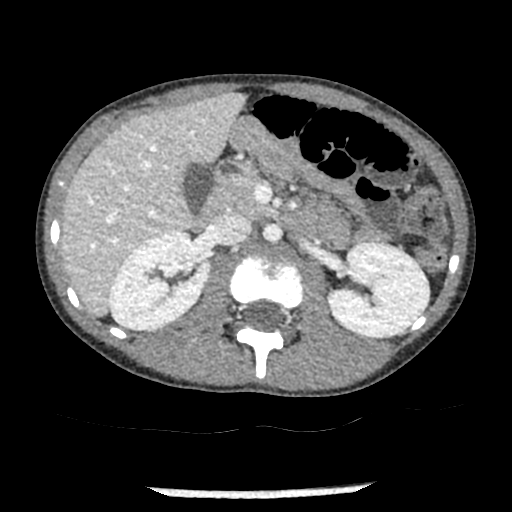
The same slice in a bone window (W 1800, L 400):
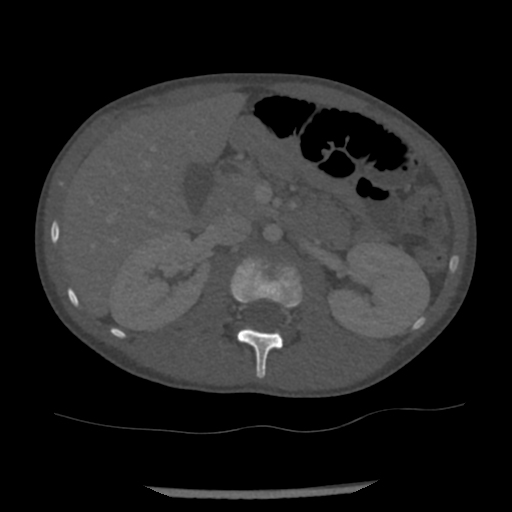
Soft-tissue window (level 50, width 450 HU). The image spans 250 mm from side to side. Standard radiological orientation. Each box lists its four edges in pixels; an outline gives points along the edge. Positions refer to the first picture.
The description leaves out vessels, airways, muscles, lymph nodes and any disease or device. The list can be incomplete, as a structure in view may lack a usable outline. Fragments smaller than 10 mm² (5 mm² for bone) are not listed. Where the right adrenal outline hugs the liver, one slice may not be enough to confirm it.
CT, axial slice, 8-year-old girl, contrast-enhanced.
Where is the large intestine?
Outline (418, 184) (429, 184) (436, 187) (445, 202) (452, 239) (447, 266) (441, 273) (427, 271) (416, 257) (416, 248) (427, 247) (428, 241) (421, 235) (402, 233) (401, 231) (402, 203) (415, 191) (415, 186).
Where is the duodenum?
Outline (227, 159) (233, 159) (247, 164) (254, 170) (254, 173) (252, 176) (246, 176) (240, 173) (225, 174) (220, 182) (222, 199) (221, 214) (209, 223) (203, 230) (198, 233) (194, 233) (190, 226) (212, 191) (215, 169) (221, 161); left=280, top=209, right=318, bottom=237.
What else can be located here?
Spinal canal: left=243, top=302, right=285, bottom=331
Liver: outline (234, 92) (244, 92) (246, 97) (231, 122) (220, 154) (212, 161) (192, 161) (183, 172) (181, 193) (191, 217) (189, 225) (152, 236) (132, 249) (116, 269) (107, 293) (106, 314) (93, 316) (78, 297) (62, 254) (64, 202) (73, 176) (89, 155) (126, 122)
Gallbladder: left=183, top=163, right=215, bottom=215
Pancreas: left=222, top=175, right=270, bottom=220
Small intestine: outline (268, 92) (365, 112) (386, 124) (417, 150) (421, 158) (417, 173) (396, 190) (399, 232) (394, 241) (362, 240) (341, 249) (325, 247) (317, 237) (320, 215) (315, 209) (302, 207) (302, 201) (330, 200) (349, 220) (352, 232) (362, 226) (364, 220) (341, 197) (308, 184) (300, 173) (289, 180) (284, 196) (276, 195) (268, 178) (257, 174) (251, 160) (230, 147) (229, 136) (236, 119) (255, 98)
Right kidney: outline (175, 232) (186, 232) (190, 236) (187, 253) (176, 260) (151, 263) (146, 280) (148, 283) (163, 280) (169, 287) (175, 288) (183, 284) (206, 260) (210, 263) (210, 269) (199, 298) (190, 309) (163, 327) (134, 331) (121, 326) (113, 319) (109, 308) (109, 295) (119, 267) (144, 243)
Left kidney: outline (364, 242) (380, 242) (400, 249) (418, 264) (428, 280) (430, 293) (425, 308) (407, 328) (395, 335) (371, 337) (355, 333) (342, 326) (330, 309) (328, 297) (333, 289) (354, 290) (366, 306) (376, 305) (372, 289) (350, 268) (346, 259) (348, 250)
Bones: left=50, top=220, right=60, bottom=244; left=67, top=287, right=79, bottom=307; left=110, top=327, right=126, bottom=338; outline (248, 257) (260, 258) (263, 260) (263, 265) (268, 263) (268, 267) (263, 271) (271, 279) (275, 278) (276, 272) (274, 270) (278, 265) (294, 267) (300, 277) (299, 283) (302, 287) (301, 301) (292, 307) (285, 307) (279, 302) (264, 297) (246, 303) (238, 301) (230, 291) (230, 281); outline (246, 327) (268, 333) (277, 331) (279, 332) (283, 340) (283, 345) (279, 349) (272, 348) (268, 352) (266, 358) (265, 375) (262, 378) (259, 378) (256, 375) (256, 356) (254, 348) (251, 345) (244, 342) (240, 342) (237, 339) (237, 333) (241, 329); left=412, top=316, right=425, bottom=329; left=449, top=255, right=458, bottom=272
Skin surface: outline (230, 73) (308, 76) (359, 90) (398, 111) (429, 134) (450, 157) (463, 180) (475, 224) (474, 261) (465, 295) (452, 318) (432, 341) (397, 370) (371, 385) (347, 393) (314, 397) (202, 391) (166, 385) (131, 373) (99, 354) (70, 330) (50, 303) (37, 264) (36, 218) (46, 178) (69, 139) (94, 113) (128, 94) (167, 81)